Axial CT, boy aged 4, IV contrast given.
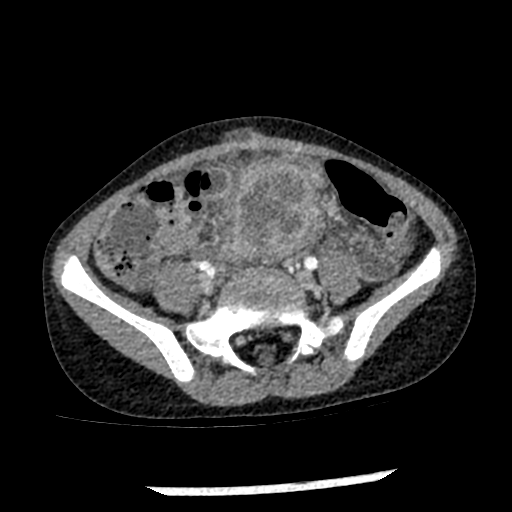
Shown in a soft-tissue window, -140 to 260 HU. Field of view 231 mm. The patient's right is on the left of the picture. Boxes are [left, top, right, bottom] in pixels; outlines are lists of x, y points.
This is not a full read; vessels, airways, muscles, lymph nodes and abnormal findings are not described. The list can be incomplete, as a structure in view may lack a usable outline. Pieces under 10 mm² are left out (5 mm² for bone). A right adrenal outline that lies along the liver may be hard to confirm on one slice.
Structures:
- Small intestine: outline 208,163 222,164 234,175 228,223 221,247 209,260 184,255 171,256 170,224 180,199 178,178 185,171; outline 357,224 366,225 374,234 392,243 405,236 415,226 419,228 415,248 398,273 391,279 386,281 366,280 357,274 348,247 350,234; 15.6 cm²
- Large intestine: outline 161,177 171,177 178,190 177,204 168,225 169,247 151,286 142,292 130,291 99,270 92,256 92,246 102,222 114,206 140,184; outline 277,153 307,156 318,164 322,172 324,160 348,160 407,203 413,214 412,226 393,241 375,232 341,206 324,174 325,224 311,247 284,259 241,260 227,255 225,239 238,176 249,163; 40.2 cm²
- Bones: outline 71,256 77,258 93,283 113,302 129,312 160,324 171,331 193,369 193,374 189,380 181,381 174,375 160,350 142,331 105,308 63,286 61,276 65,263; outline 224,306 236,308 241,306 254,311 267,312 267,317 265,316 262,321 236,331 228,338 232,351 242,362 253,369 252,372 225,361 221,355 213,356 201,351 188,339 186,328 189,324 207,320 219,308; outline 294,311 301,311 304,315 303,316 307,320 313,323 326,335 318,346 310,347 312,349 310,353 304,354 300,351 295,358 292,359 299,345 299,340 302,331 301,326 298,323 284,323 276,316 274,316 276,313 279,316 283,312; [328, 318, 342, 333]; outline 433,248 439,252 440,256 440,270 438,274 392,304 373,327 363,354 354,360 348,359 345,350 356,318 363,311 400,286 418,268
- Skin surface: outline 246,116 290,118 326,129 401,168 442,197 463,225 473,255 475,295 465,332 448,358 427,376 399,390 368,399 302,413 250,418 164,420 131,417 111,411 76,387 52,347 42,285 48,243 72,212 160,142 193,126